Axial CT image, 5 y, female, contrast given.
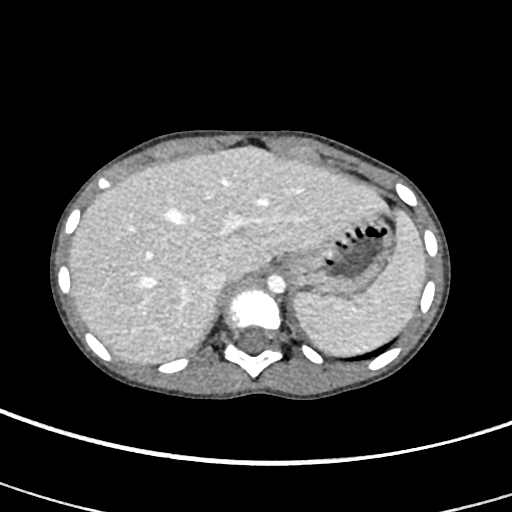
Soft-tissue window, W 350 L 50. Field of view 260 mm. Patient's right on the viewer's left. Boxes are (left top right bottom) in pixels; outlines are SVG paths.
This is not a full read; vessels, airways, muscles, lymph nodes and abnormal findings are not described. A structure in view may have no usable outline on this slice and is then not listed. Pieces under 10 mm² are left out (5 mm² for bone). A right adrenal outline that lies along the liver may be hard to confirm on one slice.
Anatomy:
- Liver: outline M243 147L341 174L378 196L388 205L389 211L357 219L311 249L278 253L266 265L243 277L230 279L224 271L204 274L202 285L215 291L218 299L199 342L189 351L164 361H126L91 331L74 299L70 252L86 209L104 191L147 168Z
- Vertebral canal: (239 328 265 353)
- Esophagus: (282 253 298 268)
- Spleen: outline M398 207L415 224L423 249L424 281L415 310L404 328L386 342L356 355L327 354L316 346L301 326L294 296L304 292L350 300L362 294L394 256Z
- Stomach: outline M376 215H379L391 230L392 244L384 265L365 286L352 293L337 294L309 288L296 279L294 271L300 264L302 254L321 247L352 224Z
- Bone: (58 268 69 291); (66 211 79 232); (86 335 109 359); (161 360 186 372); outline M229 346H232L237 350L252 357H255L267 350L279 353L280 357L268 364L257 374L251 375L239 364L229 360L226 357V350Z; (232 290 279 327); (303 347 320 362); (370 349 398 369); (396 185 415 204); (420 283 433 310); (424 231 437 255)
- Body surface (skin): outline M201 129L294 130L318 134L391 166L420 190L435 212L446 239L449 291L435 328L403 366L371 385L317 399L248 395L204 400L169 396L127 385L106 374L80 350L60 318L50 284V252L62 212L98 169L126 150L163 134Z